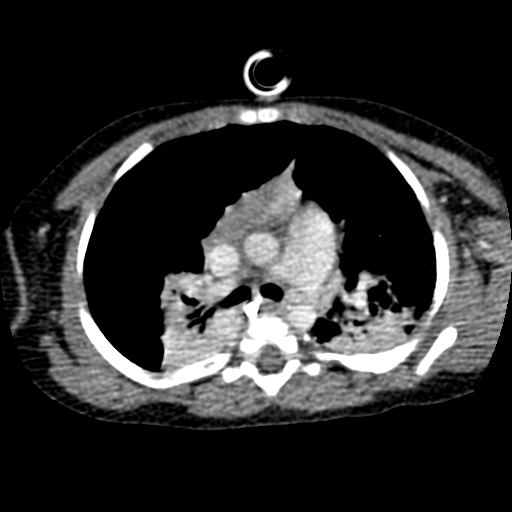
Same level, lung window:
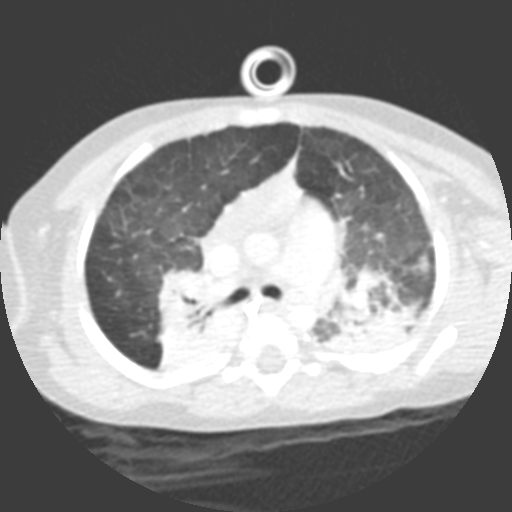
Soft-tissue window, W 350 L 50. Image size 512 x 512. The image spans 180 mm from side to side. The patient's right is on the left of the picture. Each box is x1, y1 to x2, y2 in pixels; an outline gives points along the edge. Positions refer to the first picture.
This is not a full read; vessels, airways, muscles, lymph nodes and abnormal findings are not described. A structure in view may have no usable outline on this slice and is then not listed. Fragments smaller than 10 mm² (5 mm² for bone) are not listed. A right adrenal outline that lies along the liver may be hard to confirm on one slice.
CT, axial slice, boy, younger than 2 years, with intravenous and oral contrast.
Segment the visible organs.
Right lung at outline [277, 122, 281, 125, 281, 169, 258, 186, 243, 191, 224, 207, 213, 227, 200, 240, 203, 255, 200, 270, 171, 270, 164, 275, 159, 293, 162, 312, 159, 366, 148, 369, 132, 361, 100, 329, 92, 315, 84, 282, 88, 244, 108, 196, 127, 172, 163, 144, 229, 125]. The thymus is at outline [286, 170, 290, 172, 299, 195, 296, 207, 287, 217, 275, 221, 253, 219, 219, 233, 215, 231, 224, 217, 236, 204, 266, 186]. Esophagus at x1=237 y1=300 x2=265 y2=321. Spinal canal: x1=259 y1=344 x2=283 y2=369. Left lung: outline [284, 122, 325, 126, 355, 136, 372, 146, 400, 174, 415, 197, 433, 248, 435, 279, 429, 302, 424, 308, 420, 309, 414, 302, 404, 304, 385, 273, 366, 265, 351, 272, 342, 267, 346, 221, 343, 218, 335, 220, 318, 201, 304, 194, 294, 178, 293, 159, 283, 164]. The bones are at x1=77 y1=213 x2=93 y2=272; outline [82, 309, 106, 340, 123, 357, 140, 368, 153, 380, 168, 378, 184, 366, 202, 361, 215, 353, 229, 355, 223, 366, 212, 373, 168, 387, 152, 387, 129, 377, 112, 365, 98, 351, 82, 325, 80, 317, 80, 310]; outline [143, 144, 148, 144, 151, 148, 123, 173, 116, 177, 116, 174, 123, 164]; outline [295, 359, 299, 362, 299, 365, 273, 395, 269, 395, 261, 386, 255, 382, 252, 377, 246, 374, 242, 374, 231, 381, 226, 381, 223, 378, 222, 374, 222, 372, 227, 368, 239, 368, 245, 361, 248, 361, 252, 364, 256, 368, 257, 373, 261, 376, 279, 374, 283, 371, 286, 364, 290, 360]; x1=240 y1=108 x2=277 y2=123; x1=240 y1=315 x2=296 y2=354; x1=304 y1=364 x2=319 y2=374; outline [413, 340, 417, 341, 413, 349, 403, 360, 392, 368, 377, 373, 373, 371, 353, 369, 348, 367, 338, 359, 321, 359, 317, 356, 317, 354, 319, 353, 334, 353, 347, 356, 352, 356, 355, 354, 375, 354, 392, 350]; outline [390, 153, 402, 162, 414, 175, 425, 194, 428, 202, 427, 206, 422, 203, 412, 186, 393, 162, 389, 155]; outline [449, 327, 454, 328, 456, 331, 456, 336, 453, 343, 444, 349, 432, 361, 428, 368, 422, 374, 417, 373, 418, 366, 426, 356, 434, 342, 439, 335]; outline [437, 231, 446, 243, 448, 251, 449, 269, 448, 282, 445, 294, 437, 309, 431, 314, 436, 301, 435, 289, 437, 282, 437, 259, 434, 238, 435, 232]. The skin surface is at outline [275, 94, 348, 96, 381, 102, 440, 126, 490, 157, 510, 220, 511, 268, 499, 332, 473, 389, 448, 401, 396, 407, 375, 415, 218, 430, 102, 421, 77, 413, 44, 394, 28, 372, 16, 344, 2, 288, 0, 242, 17, 204, 79, 143, 126, 114, 172, 102].